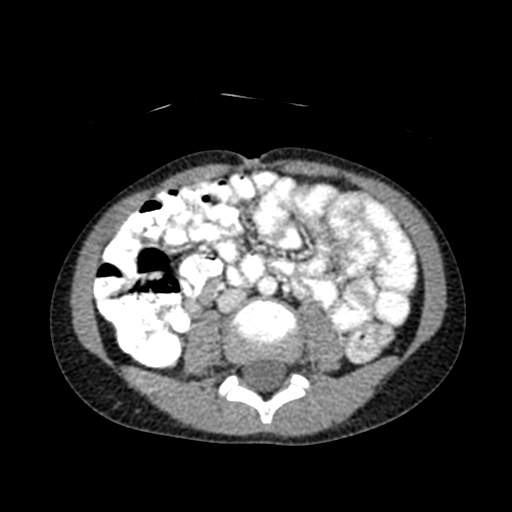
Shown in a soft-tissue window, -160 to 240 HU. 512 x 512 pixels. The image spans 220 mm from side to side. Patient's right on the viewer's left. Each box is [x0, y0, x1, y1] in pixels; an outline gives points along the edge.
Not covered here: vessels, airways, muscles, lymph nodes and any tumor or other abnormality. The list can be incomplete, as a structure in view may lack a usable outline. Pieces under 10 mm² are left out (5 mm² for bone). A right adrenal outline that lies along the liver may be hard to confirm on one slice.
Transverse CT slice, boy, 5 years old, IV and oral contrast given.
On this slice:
Large bowel: outline 147,246 160,248 169,255 181,287 182,302 191,318 188,330 180,336 181,358 172,369 150,369 124,354 116,340 116,330 98,312 94,301 93,276 97,264 110,261 126,276 133,278 137,274 136,255; [345, 323, 395, 364]. Small bowel: outline 253,171 287,174 308,186 328,183 341,192 363,190 390,213 408,238 417,258 418,278 411,294 409,314 402,325 397,327 386,322 365,321 344,338 319,306 310,299 300,298 290,278 279,271 264,275 249,288 222,281 214,288 207,305 191,313 184,300 178,268 165,248 154,244 140,247 134,256 135,273 132,276 113,259 103,257 113,235 155,192 231,172. Bone: outline 295,374 303,377 308,383 308,386 303,389 304,394 300,397 289,400 278,407 272,414 271,420 268,423 264,423 262,421 260,413 253,406 241,401 229,400 226,397 226,394 222,395 219,391 225,380 230,376 234,376 237,379 237,384 239,386 253,392 263,402 267,402 278,393 286,389 291,383 292,376; [234, 300, 295, 342]. Body surface (skin): outline 283,147 320,150 367,166 405,188 433,216 455,257 465,297 463,340 445,378 420,403 383,425 341,439 307,445 215,443 159,435 121,425 92,409 64,377 50,336 50,303 54,285 72,244 84,226 121,190 182,156 205,150 254,155.